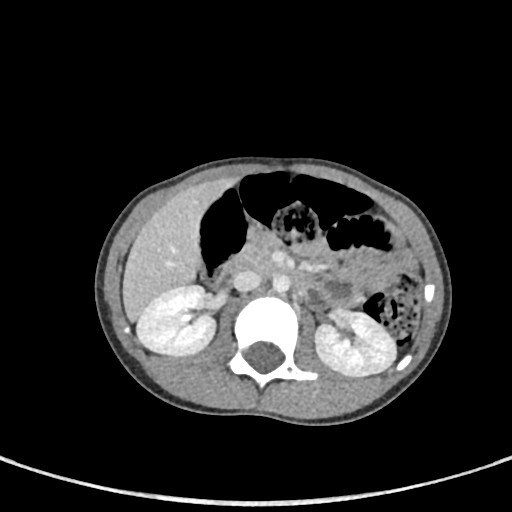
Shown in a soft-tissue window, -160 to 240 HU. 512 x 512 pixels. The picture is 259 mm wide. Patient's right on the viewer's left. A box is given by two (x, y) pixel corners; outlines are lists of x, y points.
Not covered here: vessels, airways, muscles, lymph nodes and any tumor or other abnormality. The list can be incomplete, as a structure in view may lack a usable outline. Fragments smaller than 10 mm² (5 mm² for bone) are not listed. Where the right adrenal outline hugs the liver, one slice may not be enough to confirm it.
Axial CT image, girl, 5 years old, with contrast.
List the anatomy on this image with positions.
Spinal canal: outline (260, 341) (266, 341) (275, 344) (283, 354) (283, 359) (281, 363) (269, 371) (264, 372) (255, 369) (249, 364) (246, 359) (246, 351) (248, 347)
Liver: outline (229, 176) (238, 178) (223, 189) (198, 218) (195, 232) (197, 262) (193, 276) (186, 283) (156, 294) (135, 320) (130, 321) (123, 302) (123, 274) (132, 244) (143, 226) (180, 191)
Duodenum: outline (242, 254) (253, 254) (260, 258) (271, 259) (282, 266) (306, 275) (309, 279) (309, 284) (303, 291) (299, 292) (295, 290) (291, 279) (284, 273) (275, 274) (269, 280) (264, 280) (256, 272) (246, 269) (235, 273) (231, 277) (229, 284) (226, 287) (216, 289) (213, 285) (224, 266) (232, 259)
Small intestine: outline (368, 212) (384, 216) (403, 233) (418, 261) (419, 275) (398, 274) (382, 288) (366, 294) (354, 308) (329, 307) (312, 311) (304, 304) (303, 296) (312, 282) (311, 274) (330, 269) (329, 263) (311, 263) (305, 259) (296, 262) (281, 249) (273, 250) (269, 256) (246, 250) (254, 232) (262, 232) (284, 248) (291, 248) (318, 240) (344, 218)
Large intestine: outline (269, 170) (302, 172) (340, 182) (364, 192) (377, 205) (369, 211) (341, 218) (314, 240) (292, 246) (284, 246) (268, 233) (255, 230) (245, 248) (220, 268) (209, 287) (198, 282) (195, 279) (199, 266) (197, 232) (203, 213) (242, 177); outline (403, 274) (420, 279) (423, 286) (423, 303) (415, 335) (410, 344) (400, 351) (389, 331) (370, 315) (363, 312) (360, 305) (368, 295) (382, 290)
Right kidney: outline (196, 284) (204, 290) (204, 302) (193, 310) (192, 319) (201, 315) (210, 315) (215, 319) (216, 329) (210, 342) (195, 353) (177, 356) (164, 355) (145, 347) (136, 334) (136, 324) (144, 308) (158, 295) (168, 290)
Left kidney: outline (336, 309) (365, 314) (390, 335) (395, 343) (396, 357) (386, 369) (369, 376) (351, 376) (335, 371) (320, 359) (314, 342) (318, 326) (329, 324) (345, 338) (355, 337) (351, 325) (334, 311)
Bones: outline (259, 298) (277, 298) (292, 309) (297, 319) (293, 362) (298, 369) (313, 373) (315, 375) (313, 379) (275, 377) (261, 384) (250, 375) (232, 370) (230, 363) (238, 353) (260, 374) (273, 371) (286, 358) (282, 350) (271, 341) (259, 340) (243, 348) (238, 345) (236, 336) (238, 316) (249, 303); (398, 357)-(409, 368); (425, 286)-(433, 299)
Skin surface: outline (238, 157) (311, 158) (346, 166) (407, 197) (431, 224) (445, 255) (451, 281) (447, 327) (436, 352) (420, 375) (377, 411) (334, 425) (301, 425) (254, 415) (213, 415) (189, 411) (145, 389) (125, 369) (110, 346) (96, 308) (95, 276) (102, 245) (119, 214) (136, 195) (158, 182) (207, 162)